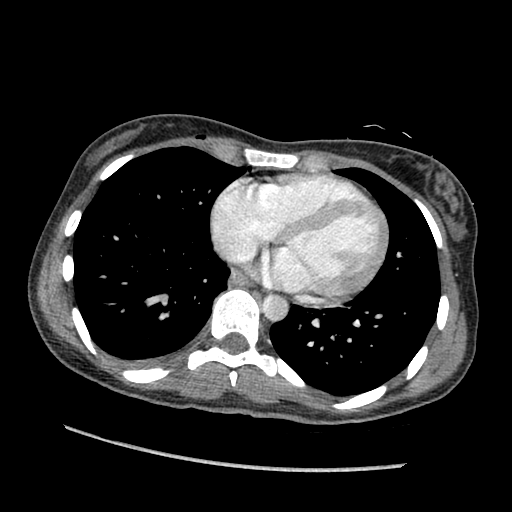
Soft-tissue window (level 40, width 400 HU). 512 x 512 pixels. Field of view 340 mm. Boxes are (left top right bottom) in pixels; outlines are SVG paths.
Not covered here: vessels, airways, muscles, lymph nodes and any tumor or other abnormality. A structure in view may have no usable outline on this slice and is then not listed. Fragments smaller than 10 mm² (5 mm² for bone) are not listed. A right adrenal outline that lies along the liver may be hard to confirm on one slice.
Axial CT, 16-year-old girl, with intravenous contrast.
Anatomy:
| Label | Position |
|---|---|
| Right lung | outline M180 146L196 148L243 170L218 194L209 213L212 248L229 270L226 286L213 299L211 312L203 326L180 348L153 357L121 358L105 351L92 339L76 302L74 235L82 214L107 178L134 158L162 148Z with a hole M161 293L168 295L165 305L146 303L149 297Z |
| Right breast | outline M164 114L190 116L195 121L193 133L133 147L117 153L106 160L87 179L79 178L74 174L73 170L82 154L104 133L139 118Z |
| Heart | outline M278 172H329L345 177L362 186L383 213L388 226L385 256L371 280L350 299L324 306L303 305L266 289L215 251L210 215L219 194L241 176Z |
| Vertebral canal | outline M231 332H237L246 339L245 349L241 353L230 354L226 352L220 344L222 338L226 334Z |
| Esophagus | outline M231 268L240 271L246 277L249 285L229 287L228 279L232 272Z |
| Left lung | outline M347 168H358L378 176L417 207L435 245L439 300L435 318L423 342L402 369L375 387L340 395L304 380L276 350L270 329L284 320L294 306H298L307 314L315 311L321 314L320 317L311 316L309 320V324L318 330L327 310H350L354 307L351 302L365 290L386 261L390 245L388 218L366 186L340 173Z with a hole M380 311L384 316L375 320L373 315Z with a hole M356 317L362 323L358 328L350 323Z with a hole M341 331L334 342L329 338L332 333Z with a hole M345 335H350L354 340L348 344L344 338Z with a hole M310 339L316 343L312 348H305L304 344Z |
| Left breast | outline M354 141L405 148L428 156L445 166L460 182L471 202L476 222L473 244L462 251L452 249L442 219L434 206L420 192L395 175L349 154L348 145Z |
| Bone | outline M66 256H69L73 262V274L68 280L64 278L62 273V264Z; outline M75 211H78L80 213L79 221L72 233L66 235L65 227L67 221Z; outline M74 308L79 312L83 320L89 335V340L95 353L90 351L86 346L75 326L72 318V310Z; outline M128 155H130L131 157L110 175L103 179L100 177L102 172L112 162Z; outline M153 368H159L164 371L166 370L167 373L159 379L144 383L131 381L127 379L123 374L127 370H141Z; outline M238 289L247 292L258 307L255 350L260 355L269 356L275 361L282 360L302 380V386L294 385L277 371L274 375H268L252 363L232 367L211 360L194 369L188 367L189 356L196 350L205 352L216 347L230 355H237L250 349L245 336L237 331H230L220 338L212 334V317L218 299Z; (229 371 237 385); outline M247 149H255L259 151L260 150L271 154H288L295 156L297 160L290 167H278L273 165H253L250 164L246 159Z; outline M382 386L385 387V391L376 400L372 402L362 406L347 409H340L334 406L335 404L343 403L353 397Z; outline M424 346L427 348L426 358L419 369L410 378H408V366L416 354Z; outline M416 200L427 209L433 218L440 232L442 240L440 247L437 245L428 222L417 204Z; outline M442 296H445L448 300V314L444 326L440 329L437 324V314L440 299Z |
| Body surface (skin) | outline M156 114L200 116L284 142L373 140L421 152L444 165L469 196L477 223L472 276L477 295V335L473 358L460 381L441 398L392 417L321 427L281 419L153 405L106 389L64 365L45 344L30 311L28 275L34 250L72 169L89 145L120 124Z |